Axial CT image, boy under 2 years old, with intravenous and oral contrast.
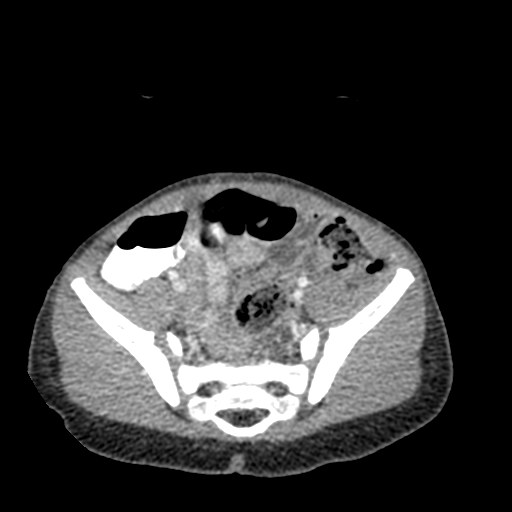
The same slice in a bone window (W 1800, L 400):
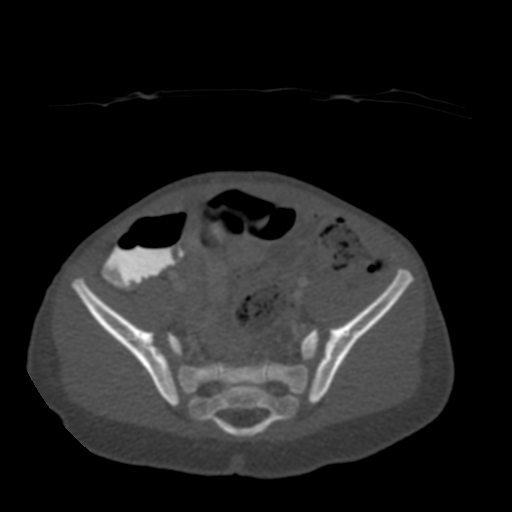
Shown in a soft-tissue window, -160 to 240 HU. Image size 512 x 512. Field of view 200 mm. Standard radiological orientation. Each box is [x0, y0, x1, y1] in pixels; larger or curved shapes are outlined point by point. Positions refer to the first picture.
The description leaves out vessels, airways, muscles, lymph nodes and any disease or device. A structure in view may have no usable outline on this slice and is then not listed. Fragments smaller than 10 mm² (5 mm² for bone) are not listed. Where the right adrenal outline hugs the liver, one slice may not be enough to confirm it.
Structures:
Large intestine: outline 179,208 189,210 192,233 185,244 185,255 176,264 129,291 110,285 100,277 102,263 120,233 135,216; outline 265,267 276,268 287,276 297,295 299,310 291,320 269,337 258,341 247,341 235,333 231,324 231,275 235,272 250,272; outline 333,214 347,217 366,242 383,255 390,266 386,273 375,279 365,279 357,271 343,276 338,276 331,271 321,247 320,238 315,230 329,215
Small intestine: outline 232,186 246,187 283,202 317,208 322,212 311,231 327,269 321,282 307,274 293,279 279,267 269,264 233,269 228,274 228,323 233,338 252,345 264,344 268,350 267,355 255,363 211,356 200,343 199,334 191,332 181,316 187,296 182,263 188,256 188,245 194,236 191,207 205,196
Bones: outline 78,277 82,277 93,292 117,312 138,327 154,333 153,343 166,357 175,383 179,396 177,405 172,406 159,394 149,375 143,372 142,365 93,318 71,286 72,281; [166, 332, 182, 356]; outline 266,360 290,366 303,364 308,370 305,389 298,394 278,380 268,380 258,385 277,399 289,394 295,396 298,405 291,417 276,420 252,436 236,436 226,433 211,419 199,420 190,414 188,403 192,397 211,398 224,390 226,385 213,379 201,382 195,391 185,393 177,377 182,364 200,367 220,362 240,367 257,366 with a hole 229,407 263,407 270,414 251,427 237,428 214,414 219,409; [300, 328, 319, 360]; outline 398,268 408,270 414,278 413,281 390,310 354,344 326,393 318,401 311,403 308,400 308,392 316,367 323,356 329,329 351,319 374,300 391,282
Skin surface: outline 246,172 279,174 315,186 377,218 411,245 427,272 450,344 452,381 443,406 422,427 374,453 282,477 191,473 118,461 93,451 69,430 48,404 29,367 34,323 52,281 88,237 160,189 197,175